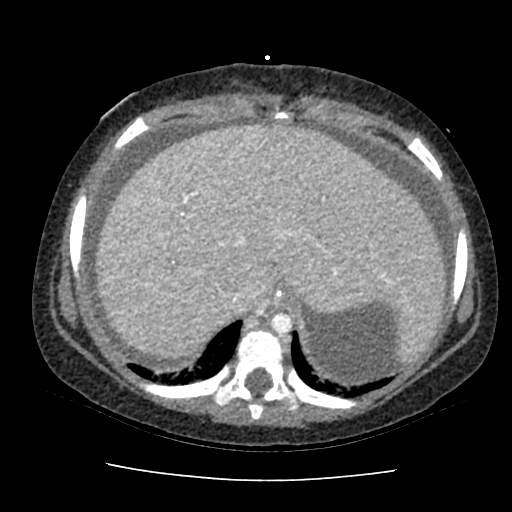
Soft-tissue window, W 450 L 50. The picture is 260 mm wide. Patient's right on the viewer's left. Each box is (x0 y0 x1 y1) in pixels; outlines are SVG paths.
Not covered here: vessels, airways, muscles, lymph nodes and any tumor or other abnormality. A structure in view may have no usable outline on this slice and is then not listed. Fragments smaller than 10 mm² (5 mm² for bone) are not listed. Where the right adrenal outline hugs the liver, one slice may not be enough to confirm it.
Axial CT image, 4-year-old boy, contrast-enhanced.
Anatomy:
[{"structure": "liver", "location": ["outline M242 124L300 126L328 134L399 183L423 207L437 234L443 255L445 299L438 330L417 359L402 364L397 358V319L390 303L373 302L330 313H316L284 283L269 287L253 309L220 324L191 353L180 359L161 361L143 356L127 347L116 335L102 308L95 275L96 245L110 206L136 170L164 148L201 132Z"]},
{"structure": "right lung", "location": ["outline M233 324L237 325L239 331L231 355L216 371H212V368L210 366L206 371H204L202 361L208 347L223 330Z"]},
{"structure": "vertebral canal", "location": ["outline M256 371L264 372L268 375L270 380L269 386L262 392L254 391L248 385L249 377L252 373Z"]},
{"structure": "esophagus", "location": ["outline M280 285L289 287L294 292L296 299L294 306L284 312H276L272 310L267 300V296L270 289Z"]},
{"structure": "bone", "location": ["outline M82 196L85 198L86 211L82 231L80 256L77 264V269L75 271L70 255V228L75 207Z", "outline M138 118L142 119L148 127L147 129L139 133L120 147H116V143L121 135Z", "outline M257 331L268 332L277 338L281 350V379L291 393L295 389L288 382V376L293 370L311 389L354 404L347 408L325 407L302 401L295 394L294 401L287 396L267 400L264 396L273 386V381L271 374L262 366L255 367L244 378V387L250 393L248 399L236 396L219 404L216 401V390L189 398H167L146 389L147 385L183 386L208 380L226 366L228 372L218 384L219 388L225 386L236 373L243 338L250 332Z", "(249 404 262 419)", "(275 112 287 118)", "(290 404 296 409)", "outline M415 138L419 139L420 142L437 162L441 172V176L439 179L408 147Z", "outline M460 232L464 234L466 241L467 266L463 286L458 297L455 300L453 294L455 259L457 241Z"]},
{"structure": "body surface (skin)", "location": ["outline M240 63L322 67L386 88L417 107L437 125L471 177L487 218L495 255L498 289L495 329L478 368L458 387L421 413L376 431L324 443L277 446L212 443L167 433L108 411L66 385L44 359L32 319L34 270L51 203L71 159L98 121L128 95L179 74Z"]}]